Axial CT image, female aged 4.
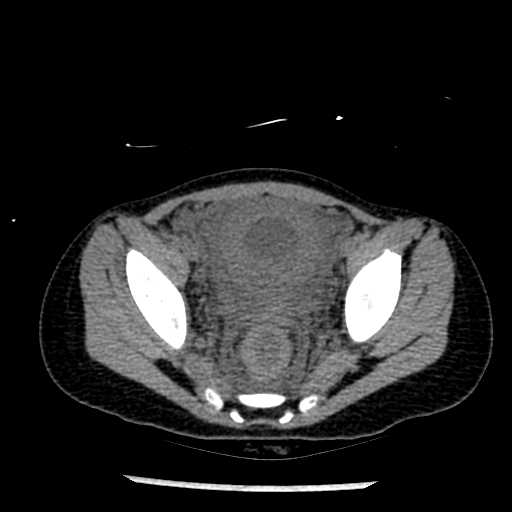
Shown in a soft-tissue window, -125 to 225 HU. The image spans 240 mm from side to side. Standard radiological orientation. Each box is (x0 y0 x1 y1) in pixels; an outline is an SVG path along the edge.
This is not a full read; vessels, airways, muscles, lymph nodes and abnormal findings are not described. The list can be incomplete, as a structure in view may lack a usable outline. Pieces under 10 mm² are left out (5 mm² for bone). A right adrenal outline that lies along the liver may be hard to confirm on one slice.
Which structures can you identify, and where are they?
- Urinary bladder: outline M264 198L287 200L301 206L319 228V260L307 281L296 287L281 290L242 287L232 279L223 262L221 246L226 223L244 206Z
- Rectum: (240 324 293 383)
- Uterus and cervix: (253 297 298 325)
- Bones: outline M131 250L139 252L148 259L170 281L181 296L186 318V332L182 344L177 348L169 344L154 330L133 298L126 272V259Z; (206 389 221 407); (231 412 242 422); (240 394 283 407); (280 413 292 423); (300 395 317 411); outline M387 249L400 257V285L397 300L383 325L368 338L356 341L350 335L345 319V299L348 289L360 270Z
- Skin surface: outline M236 168H287L305 172L372 202L423 214L450 229L463 243L479 271L493 322L489 358L469 394L444 411L401 423L375 435L325 443L283 437L229 438L215 442L191 439L113 417L67 395L50 376L38 337L44 293L64 251L89 222L109 208L162 192L194 178Z